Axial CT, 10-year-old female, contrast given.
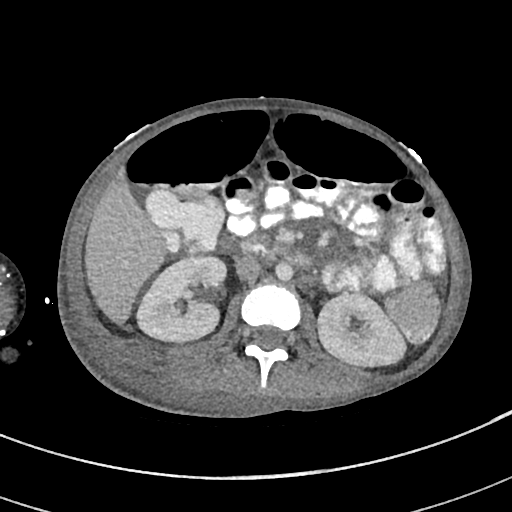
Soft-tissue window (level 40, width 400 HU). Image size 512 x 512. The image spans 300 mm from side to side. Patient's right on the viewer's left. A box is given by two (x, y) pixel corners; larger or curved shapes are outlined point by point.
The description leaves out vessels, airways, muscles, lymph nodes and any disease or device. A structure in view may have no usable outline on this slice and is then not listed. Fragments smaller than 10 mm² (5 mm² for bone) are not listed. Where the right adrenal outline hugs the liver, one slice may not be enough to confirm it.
Structures:
| Structure | Location |
|---|---|
| Spinal canal | (254, 325)-(282, 349) |
| Liver | outline (122, 168) (127, 189) (159, 234) (166, 253) (142, 283) (128, 317) (118, 323) (105, 314) (92, 292) (86, 256) (90, 226) (98, 202) |
| Duodenum | outline (255, 233) (265, 234) (275, 242) (292, 246) (307, 253) (313, 261) (311, 269) (309, 271) (305, 271) (283, 259) (278, 258) (273, 261) (266, 261) (249, 254) (243, 249) (240, 242) (244, 238) |
| Small intestine | outline (269, 157) (279, 157) (316, 178) (353, 186) (382, 187) (410, 177) (418, 180) (433, 202) (445, 236) (447, 262) (443, 276) (440, 279) (417, 277) (379, 298) (353, 291) (331, 295) (322, 285) (323, 265) (361, 251) (379, 252) (378, 236) (358, 235) (319, 217) (255, 229) (242, 238) (226, 233) (223, 230) (226, 204) (215, 190) (255, 162) |
| Large intestine | outline (232, 109) (265, 110) (270, 117) (269, 130) (251, 163) (213, 190) (224, 208) (215, 251) (173, 257) (144, 210) (149, 192) (130, 181) (125, 169) (126, 160) (146, 140) (178, 122); outline (298, 111) (324, 116) (381, 140) (404, 161) (408, 174) (392, 183) (359, 185) (302, 170) (277, 149) (273, 135) (276, 121) (282, 114); outline (420, 278) (430, 280) (437, 287) (441, 308) (439, 320) (430, 337) (425, 341) (414, 343) (406, 337) (388, 314) (383, 300) (386, 294) (404, 288) |
| Right kidney | outline (199, 256) (214, 257) (226, 265) (225, 277) (212, 285) (205, 287) (200, 281) (187, 284) (194, 291) (190, 300) (192, 303) (203, 302) (217, 308) (219, 319) (215, 328) (204, 337) (179, 343) (162, 341) (146, 334) (138, 326) (137, 314) (147, 291) (166, 268) (180, 260) |
| Left kidney | outline (342, 294) (358, 294) (370, 298) (391, 320) (405, 340) (405, 353) (399, 361) (377, 367) (356, 366) (337, 359) (323, 347) (317, 331) (318, 316) (332, 298) |
| Skeleton | (242, 285)-(299, 330); outline (249, 345) (256, 345) (265, 352) (270, 352) (276, 348) (279, 348) (284, 350) (287, 354) (286, 359) (275, 360) (272, 363) (267, 372) (264, 386) (262, 386) (261, 381) (262, 378) (259, 360) (255, 356) (248, 355) (245, 352) (246, 347) |
| Outer skin contour | (1, 255)-(25, 362); outline (272, 97) (322, 106) (352, 116) (408, 148) (421, 160) (453, 209) (469, 251) (471, 287) (461, 326) (444, 354) (426, 371) (385, 393) (342, 407) (322, 411) (283, 411) (245, 419) (215, 419) (174, 415) (131, 401) (109, 389) (85, 367) (72, 349) (60, 321) (56, 302) (58, 263) (64, 229) (74, 200) (95, 168) (120, 143) (142, 128) (214, 102) |